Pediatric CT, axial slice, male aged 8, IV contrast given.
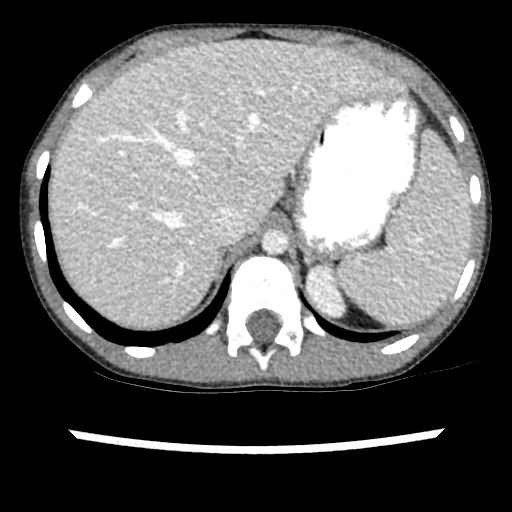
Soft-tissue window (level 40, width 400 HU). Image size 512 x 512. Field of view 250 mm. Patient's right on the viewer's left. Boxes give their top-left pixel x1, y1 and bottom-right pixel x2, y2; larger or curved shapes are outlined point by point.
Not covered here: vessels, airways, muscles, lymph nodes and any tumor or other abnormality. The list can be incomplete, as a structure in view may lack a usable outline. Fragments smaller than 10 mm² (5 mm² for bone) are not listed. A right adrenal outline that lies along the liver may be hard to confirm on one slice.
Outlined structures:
[{"structure": "right lung", "location": ["outline [43, 189, 47, 207, 46, 218, 57, 267, 70, 290, 100, 318, 130, 332, 169, 330, 197, 318, 214, 301, 225, 282, 225, 295, 211, 320, 194, 335, 178, 341, 170, 340, 156, 345, 125, 345, 101, 335, 62, 296, 52, 278, 46, 250, 43, 216, 40, 209]"]},
{"structure": "liver", "location": ["outline [244, 40, 282, 41, 343, 52, 400, 79, 405, 83, 407, 93, 358, 95, 332, 106, 313, 128, 277, 197, 255, 229, 248, 229, 243, 211, 233, 203, 219, 205, 210, 212, 207, 225, 217, 244, 217, 260, 198, 302, 185, 315, 166, 325, 137, 328, 118, 323, 76, 290, 58, 256, 50, 198, 54, 167, 62, 142, 74, 121, 97, 95, 146, 62, 188, 46]"]},
{"structure": "right adrenal", "location": ["x1=214 y1=256 x2=222 y2=280"]},
{"structure": "vertebral canal", "location": ["x1=246 y1=309 x2=279 y2=342"]},
{"structure": "stomach", "location": ["outline [392, 94, 411, 96, 419, 105, 418, 161, 411, 186, 399, 198, 381, 234, 370, 246, 339, 256, 308, 253, 298, 240, 292, 206, 301, 161, 314, 130, 342, 102]"]},
{"structure": "left adrenal", "location": ["x1=304 y1=254 x2=321 y2=266"]},
{"structure": "left kidney", "location": ["x1=305 y1=262 x2=346 y2=318"]},
{"structure": "left lung", "location": ["outline [319, 318, 324, 322, 347, 332, 354, 332, 356, 334, 382, 335, 370, 341, 348, 339, 331, 333, 320, 324, 318, 320]"]},
{"structure": "spleen", "location": ["outline [427, 128, 438, 134, 463, 176, 470, 213, 467, 252, 455, 287, 434, 313, 416, 323, 389, 325, 376, 319, 340, 286, 336, 270, 349, 258, 387, 246, 386, 229, 417, 180, 421, 138]"]},
{"structure": "bone", "location": ["x1=34 y1=222 x2=45 y2=260", "x1=36 y1=151 x2=49 y2=178", "outline [65, 302, 80, 316, 89, 327, 89, 332, 83, 330, 78, 326, 65, 312, 63, 307, 63, 304]", "x1=72 y1=84 x2=92 y2=107", "x1=125 y1=347 x2=154 y2=358", "outline [262, 256, 278, 260, 292, 275, 300, 304, 300, 349, 297, 354, 292, 355, 287, 346, 275, 341, 283, 320, 275, 311, 262, 307, 251, 312, 244, 322, 252, 340, 247, 345, 240, 345, 232, 356, 228, 352, 227, 334, 232, 281, 245, 261]", "x1=251 y1=348 x2=272 y2=368", "x1=304 y1=316 x2=324 y2=335", "x1=382 y1=334 x2=418 y2=354", "x1=450 y1=117 x2=464 y2=141", "x1=454 y1=260 x2=474 y2=299", "x1=469 y1=175 x2=480 y2=203"]},
{"structure": "body surface (skin)", "location": ["outline [184, 23, 322, 24, 360, 30, 391, 42, 414, 56, 441, 81, 464, 111, 477, 137, 489, 182, 489, 250, 478, 287, 465, 313, 445, 339, 413, 368, 389, 379, 327, 388, 221, 390, 170, 385, 125, 377, 105, 369, 80, 350, 48, 314, 30, 276, 21, 241, 20, 185, 29, 150, 60, 97, 92, 61, 141, 32]"]}]